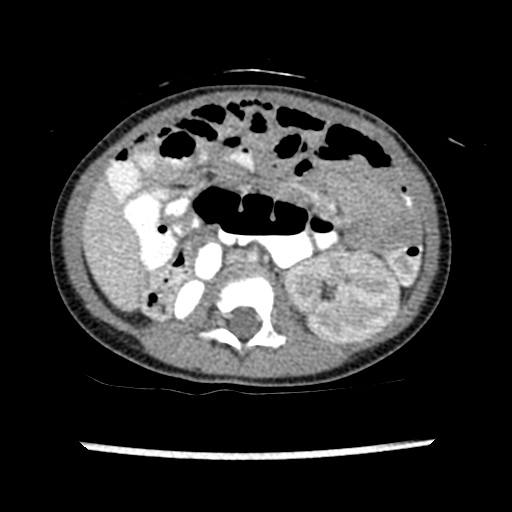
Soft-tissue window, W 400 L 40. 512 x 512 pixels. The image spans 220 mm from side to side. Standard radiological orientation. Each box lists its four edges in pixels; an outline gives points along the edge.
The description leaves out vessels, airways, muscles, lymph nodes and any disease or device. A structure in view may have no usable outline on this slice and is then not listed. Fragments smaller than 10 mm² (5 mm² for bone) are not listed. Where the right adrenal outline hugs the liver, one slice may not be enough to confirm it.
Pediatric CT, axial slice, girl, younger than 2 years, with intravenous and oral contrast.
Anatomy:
[{"structure": "spinal canal", "location": ["left=229, top=313, right=257, bottom=339"]},
{"structure": "liver", "location": ["outline (101, 179) (106, 180) (137, 237) (143, 281) (139, 304) (132, 310) (122, 308) (104, 292) (85, 260) (86, 207) (93, 189)"]},
{"structure": "small intestine", "location": ["outline (248, 97) (262, 97) (315, 112) (369, 136) (385, 148) (401, 170) (419, 212) (422, 239) (415, 245) (400, 246) (382, 253) (340, 249) (316, 254) (284, 270) (274, 264) (262, 246) (234, 246) (225, 252) (220, 269) (194, 311) (187, 317) (173, 318) (174, 299) (191, 275) (192, 248) (186, 241) (180, 241) (161, 271) (148, 271) (142, 263) (139, 237) (106, 181) (105, 165) (122, 148) (171, 116) (206, 102)"]},
{"structure": "large intestine", "location": ["outline (185, 242) (190, 243) (193, 249) (193, 277) (174, 295) (171, 302) (169, 318) (163, 321) (155, 321) (142, 311) (141, 293) (148, 289) (150, 276) (168, 264) (175, 256) (179, 247)", "left=385, top=244, right=423, bottom=286"]},
{"structure": "left kidney", "location": ["outline (353, 251) (371, 254) (385, 264) (399, 286) (399, 311) (386, 327) (366, 339) (351, 342) (323, 339) (308, 327) (306, 317) (294, 307) (286, 289) (286, 273) (314, 256)"]},
{"structure": "bones", "location": ["left=201, top=329, right=239, bottom=347", "outline (259, 277) (269, 284) (273, 292) (272, 309) (269, 314) (272, 330) (278, 336) (283, 336) (285, 338) (284, 342) (276, 347) (271, 345) (249, 344) (261, 329) (264, 321) (253, 306) (239, 305) (229, 311) (222, 311) (217, 305) (218, 302) (222, 300) (221, 294) (228, 285)"]},
{"structure": "skin surface", "location": ["outline (210, 84) (281, 84) (352, 104) (392, 128) (413, 149) (435, 179) (451, 232) (447, 281) (435, 310) (425, 324) (384, 359) (342, 379) (317, 385) (246, 387) (194, 383) (161, 375) (121, 357) (86, 332) (68, 310) (54, 278) (50, 230) (58, 198) (72, 171) (102, 138) (141, 106) (174, 92)"]}]